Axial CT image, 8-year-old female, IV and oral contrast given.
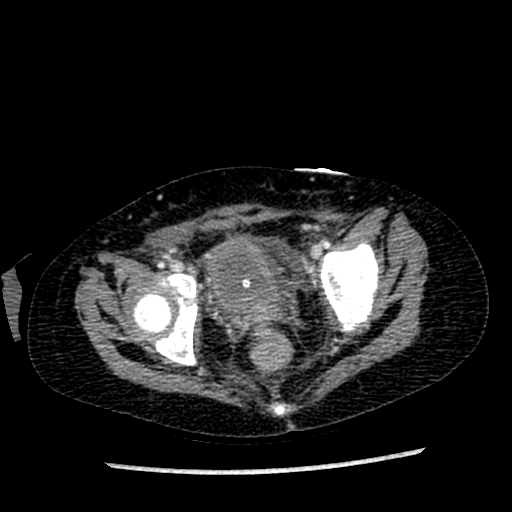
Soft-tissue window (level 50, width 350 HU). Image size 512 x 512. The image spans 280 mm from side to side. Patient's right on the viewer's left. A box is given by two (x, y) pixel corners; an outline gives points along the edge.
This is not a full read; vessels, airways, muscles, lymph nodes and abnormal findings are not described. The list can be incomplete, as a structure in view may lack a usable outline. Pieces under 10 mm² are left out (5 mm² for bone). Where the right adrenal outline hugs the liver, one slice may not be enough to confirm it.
Anatomy:
Urinary bladder: outline (233, 241) (250, 242) (261, 254) (275, 286) (275, 293) (269, 299) (244, 305) (228, 305) (219, 299) (210, 278) (208, 256) (217, 246); about 10.3 cm² on this slice
Rectum: outline (266, 323) (274, 325) (287, 338) (293, 348) (293, 357) (288, 365) (281, 371) (272, 374) (259, 372) (250, 361) (250, 339) (252, 330) (256, 326); about 5.3 cm² on this slice
Right femoral head: outline (149, 295) (157, 295) (161, 297) (165, 301) (169, 312) (168, 321) (162, 328) (158, 330) (145, 329) (141, 327) (135, 319) (134, 311) (136, 304) (139, 300); about 3.1 cm² on this slice
Other bones: outline (178, 298) (182, 299) (183, 304) (186, 307) (194, 304) (197, 307) (192, 333) (192, 349) (195, 362) (192, 364) (183, 364) (174, 361) (163, 355) (156, 348) (156, 342) (162, 338) (166, 338) (174, 330) (174, 324) (180, 313) (180, 304) (178, 302); outline (174, 274) (188, 275) (193, 278) (196, 285) (194, 297) (190, 298) (185, 296) (178, 291) (177, 286) (171, 285) (168, 277); outline (360, 244) (368, 245) (373, 253) (377, 265) (377, 286) (372, 293) (371, 309) (366, 319) (358, 322) (353, 320) (342, 322) (323, 287) (320, 275) (323, 259) (330, 252) (352, 250)
Outer skin contour: outline (231, 166) (323, 168) (373, 178) (404, 188) (445, 213) (468, 239) (487, 283) (487, 321) (471, 354) (437, 383) (395, 403) (334, 425) (274, 437) (239, 439) (187, 433) (86, 405) (50, 388) (36, 372) (1, 298) (1, 276) (12, 274) (29, 287) (78, 235) (132, 200) (182, 176)